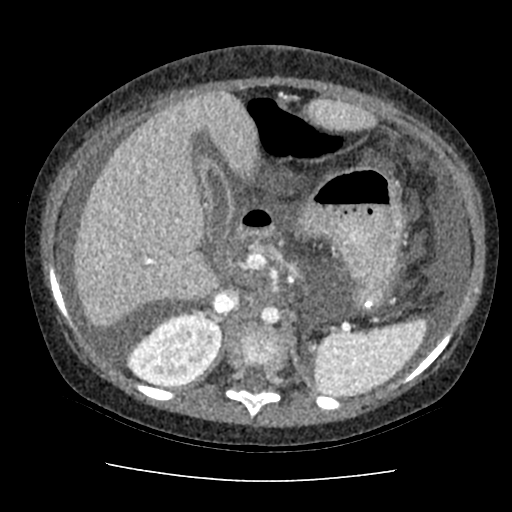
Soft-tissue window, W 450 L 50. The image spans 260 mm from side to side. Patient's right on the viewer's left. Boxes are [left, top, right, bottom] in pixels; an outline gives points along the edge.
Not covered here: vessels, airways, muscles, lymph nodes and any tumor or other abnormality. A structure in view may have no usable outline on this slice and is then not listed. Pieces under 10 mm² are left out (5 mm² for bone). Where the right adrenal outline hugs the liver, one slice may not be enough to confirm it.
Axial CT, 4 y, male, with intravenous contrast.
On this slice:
Liver at outline 222,90 238,99 254,124 258,170 255,183 245,182 214,146 205,127 193,133 193,166 202,211 199,247 217,277 215,293 201,301 151,301 116,323 91,325 84,316 78,295 74,246 82,210 100,170 120,143 153,115 190,96; [307, 98, 377, 131]. The right kidney is at outline 178,314 194,314 216,323 221,339 214,359 199,376 183,385 157,385 137,376 127,365 126,357 129,352 153,328. The right adrenal is at [191, 308, 223, 322]. Gallbladder at [196, 157, 232, 245]. Duodenum: [237, 206, 275, 238]. Large bowel: outline 254,93 274,96 289,110 299,114 317,128 345,135 348,149 325,159 309,162 291,161 269,155 261,145 256,126 245,106 247,97. Vertebral canal at [246, 371, 265, 391]. Pancreas: outline 253,242 266,242 276,246 290,261 305,274 307,278 306,280 304,282 297,281 270,258 258,253 249,252 248,245. Stomach at outline 364,163 381,166 393,174 401,192 405,224 404,262 399,286 388,309 372,317 360,315 354,309 350,283 336,251 320,240 296,242 291,234 297,204 319,180 336,170. Spleen at outline 422,317 428,323 417,349 388,380 356,395 334,397 315,392 315,359 324,337 335,333 366,331. Bone at [50, 270, 67, 315]; [138, 385, 172, 400]; outline 228,390 233,390 236,392 244,390 253,395 262,392 272,392 277,394 279,396 279,399 274,402 264,403 253,415 251,415 247,407 241,401 232,399 226,395 226,392; [316, 396, 339, 409]; outline 448,335 448,341 438,355 423,370 411,379 406,381 406,378. The body surface (skin) is at outline 257,44 295,46 347,58 369,66 412,90 439,111 467,142 485,174 495,206 498,255 493,295 479,339 455,383 440,399 420,411 367,433 337,441 291,447 208,443 164,433 103,409 74,391 59,372 42,335 30,294 24,244 28,204 46,158 68,128 102,98 150,70 209,50.